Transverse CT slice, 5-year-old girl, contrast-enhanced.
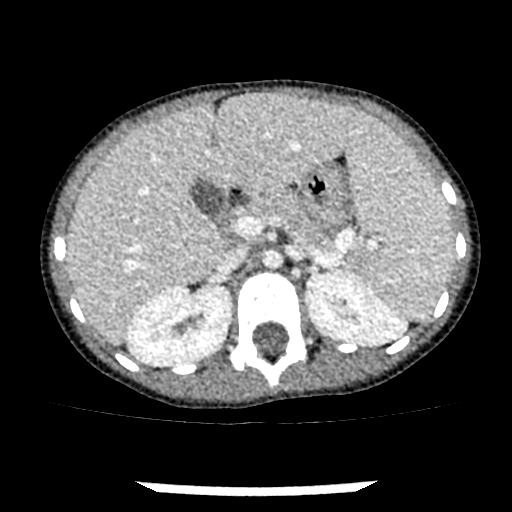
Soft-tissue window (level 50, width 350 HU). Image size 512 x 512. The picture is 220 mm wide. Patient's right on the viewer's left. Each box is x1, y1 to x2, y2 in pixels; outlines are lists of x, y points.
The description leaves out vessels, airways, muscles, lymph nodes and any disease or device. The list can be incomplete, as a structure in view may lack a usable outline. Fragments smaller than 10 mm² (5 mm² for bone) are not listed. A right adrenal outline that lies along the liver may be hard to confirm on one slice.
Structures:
| Structure | Location |
|---|---|
| Liver | outline [254, 92, 278, 93, 334, 104, 368, 115, 353, 127, 339, 154, 288, 180, 266, 203, 255, 203, 252, 193, 242, 185, 224, 184, 205, 175, 194, 178, 187, 186, 187, 198, 202, 216, 224, 233, 229, 246, 227, 254, 205, 279, 171, 284, 146, 298, 127, 319, 124, 341, 119, 345, 108, 341, 87, 318, 66, 268, 68, 229, 82, 186, 104, 157, 135, 130, 192, 108] |
| Right kidney | outline [210, 284, 227, 287, 232, 296, 229, 331, 217, 352, 174, 366, 148, 365, 130, 354, 127, 327, 145, 302, 173, 286, 185, 287, 192, 293] |
| Gallbladder | x1=189 y1=178 x2=223 y2=217 |
| Duodenum | x1=225 y1=186 x2=251 y2=212 |
| Pancreas | outline [276, 196, 293, 203, 312, 218, 330, 238, 333, 244, 332, 250, 323, 251, 316, 248, 307, 241, 285, 218, 279, 215, 273, 214, 268, 217, 262, 217, 254, 215, 250, 212, 250, 206, 264, 206, 271, 202]; outline [354, 244, 362, 245, 369, 249, 372, 253, 372, 256, 366, 263, 365, 279, 343, 268, 341, 264, 342, 259] |
| Spinal canal | x1=253 y1=322 x2=287 y2=356 |
| Stomach | outline [329, 161, 336, 161, 343, 168, 349, 183, 352, 206, 350, 221, 333, 234, 330, 234, 301, 206, 279, 193, 285, 185, 298, 176] |
| Left kidney | outline [338, 270, 361, 280, 400, 313, 408, 324, 404, 333, 377, 346, 339, 341, 321, 333, 308, 314, 306, 284, 313, 276] |
| Spleen | outline [368, 118, 386, 123, 411, 148, 438, 187, 451, 218, 453, 255, 449, 279, 431, 317, 425, 321, 403, 313, 381, 296, 368, 279, 370, 261, 380, 249, 382, 239, 365, 229, 355, 215, 345, 162, 346, 149, 354, 130] |
| Bones | x1=54 y1=237 x2=65 y2=260; x1=70 y1=298 x2=84 y2=321; x1=115 y1=354 x2=138 y2=371; x1=173 y1=363 x2=195 y2=374; outline [266, 272, 285, 278, 293, 287, 298, 300, 300, 332, 305, 349, 304, 358, 289, 364, 279, 374, 274, 385, 270, 385, 257, 368, 245, 362, 243, 369, 239, 370, 231, 360, 232, 350, 238, 345, 239, 292, 249, 278] with a hole [268, 320, 283, 324, 289, 335, 286, 354, 272, 366, 256, 356, 256, 348, 252, 342, 255, 326]; x1=338 y1=343 x2=356 y2=352; x1=386 y1=336 x2=409 y2=353; x1=434 y1=292 x2=448 y2=317; x1=442 y1=182 x2=456 y2=203; x1=455 y1=233 x2=466 y2=257 |
| Skin surface | outline [271, 79, 317, 81, 369, 92, 403, 110, 429, 134, 457, 171, 475, 210, 480, 260, 473, 292, 456, 324, 432, 350, 404, 371, 373, 387, 347, 394, 289, 399, 243, 409, 184, 409, 167, 405, 98, 370, 66, 336, 50, 305, 42, 278, 40, 242, 46, 210, 60, 178, 74, 157, 97, 132, 121, 114, 184, 88] |